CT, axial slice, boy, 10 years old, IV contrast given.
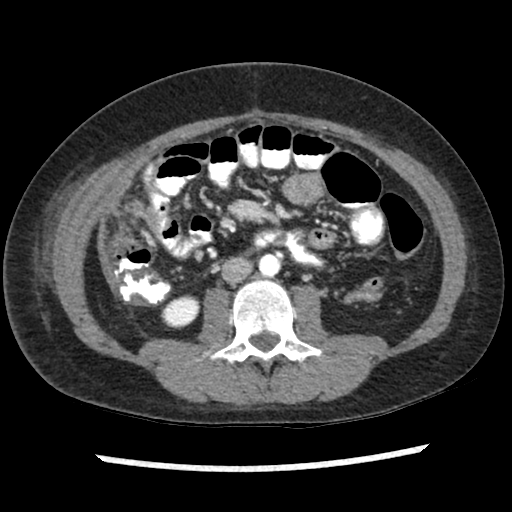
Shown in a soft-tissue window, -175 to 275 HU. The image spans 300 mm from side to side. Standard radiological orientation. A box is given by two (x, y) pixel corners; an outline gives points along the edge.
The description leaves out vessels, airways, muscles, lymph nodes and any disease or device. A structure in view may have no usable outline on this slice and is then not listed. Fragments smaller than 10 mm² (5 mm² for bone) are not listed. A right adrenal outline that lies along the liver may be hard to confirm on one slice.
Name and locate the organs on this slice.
[{"structure": "large intestine", "location": ["outline (120, 224) (127, 226) (132, 237) (152, 249) (155, 254) (152, 266) (173, 288) (167, 299) (156, 307) (139, 307) (124, 302) (110, 277) (105, 258) (105, 243) (112, 230)", "outline (299, 226) (304, 226) (306, 229) (307, 246) (315, 254) (327, 260) (327, 266) (324, 269) (309, 269) (295, 265) (290, 260) (285, 250) (280, 246) (255, 248) (252, 244) (252, 236) (259, 228) (276, 227) (284, 230) (290, 230)", "(341, 274)-(385, 305)", "(377, 191)-(425, 261)"]},
{"structure": "small intestine", "location": ["outline (253, 123) (283, 124) (295, 132) (303, 129) (333, 140) (342, 149) (366, 160) (378, 172) (383, 183) (376, 200) (385, 224) (381, 241) (373, 246) (356, 244) (346, 212) (326, 196) (307, 206) (289, 201) (282, 193) (281, 184) (298, 169) (293, 162) (283, 169) (240, 165) (229, 176) (225, 190) (208, 179) (204, 166) (194, 180) (170, 199) (167, 213) (179, 217) (184, 235) (188, 232) (191, 214) (208, 214) (214, 222) (214, 241) (194, 249) (181, 261) (162, 247) (142, 218) (123, 208) (124, 201) (130, 196) (144, 199) (141, 172) (168, 146) (187, 140) (232, 135)", "(307, 227)-(336, 250)"]},
{"structure": "right kidney", "location": ["(162, 296)-(199, 328)"]},
{"structure": "bones", "location": ["outline (265, 280) (277, 284) (286, 293) (293, 309) (292, 329) (295, 336) (301, 342) (320, 350) (320, 354) (307, 355) (301, 360) (291, 360) (282, 353) (267, 359) (251, 354) (242, 361) (236, 359) (229, 361) (224, 357) (213, 358) (212, 356) (227, 347) (236, 335) (232, 317) (238, 292) (248, 284) with a hole (264, 328) (280, 336) (280, 341) (267, 353) (260, 351) (248, 341) (251, 334)"]},
{"structure": "skin surface", "location": ["outline (232, 62) (284, 62) (314, 66) (381, 89) (408, 105) (435, 128) (472, 174) (491, 212) (499, 238) (503, 261) (503, 302) (497, 327) (486, 350) (461, 379) (444, 391) (389, 413) (341, 423) (199, 427) (141, 419) (87, 405) (51, 386) (23, 354) (1, 298) (1, 249) (20, 199) (39, 168) (77, 127) (124, 94) (171, 74)"]}]